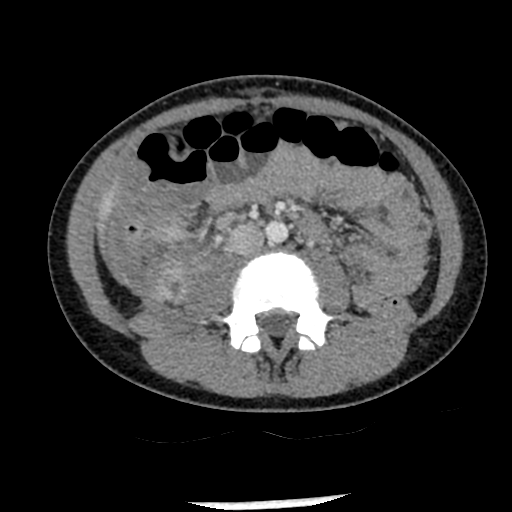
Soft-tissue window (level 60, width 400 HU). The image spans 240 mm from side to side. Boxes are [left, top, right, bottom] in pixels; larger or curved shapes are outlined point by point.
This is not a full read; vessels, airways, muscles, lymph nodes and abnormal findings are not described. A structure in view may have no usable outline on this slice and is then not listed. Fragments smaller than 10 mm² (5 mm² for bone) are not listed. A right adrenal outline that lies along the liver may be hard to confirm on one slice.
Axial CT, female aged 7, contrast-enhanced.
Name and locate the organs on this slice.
[{"structure": "liver", "location": ["outline 115,175 118,177 119,181 116,196 103,225 101,237 98,242 96,241 95,234 100,203 112,178"]},
{"structure": "large bowel", "location": ["outline 261,105 302,108 356,123 391,148 401,165 396,171 386,172 377,166 346,166 322,161 304,145 291,146 283,141 268,119 252,124 239,135 224,132 206,149 210,190 186,225 182,252 183,300 175,306 163,306 134,296 108,271 101,251 104,228 119,191 121,160 127,145 146,130 174,129 196,116", "outline 393,295 401,295 406,298 411,304 412,309 407,312 387,318 376,318 370,315 368,308 371,304 378,300"]},
{"structure": "small bowel", "location": ["outline 263,120 272,124 287,146 303,146 321,162 352,168 377,167 386,174 400,172 407,176 419,195 419,211 428,216 433,229 431,264 415,292 408,297 401,293 385,295 361,311 356,309 346,267 334,254 297,229 292,219 298,213 315,212 323,217 341,241 362,239 367,234 363,226 338,207 288,198 237,203 215,216 206,211 205,199 212,189 208,149 223,134 238,137"]},
{"structure": "bone", "location": ["outline 278,252 294,255 310,270 317,286 316,301 319,308 331,317 325,324 324,342 319,346 296,330 298,312 274,307 254,315 259,348 253,352 244,351 240,346 235,348 231,344 230,326 224,318 232,312 234,289 241,271 255,258", "[298, 336, 314, 349]"]},
{"structure": "body surface (skin)", "location": ["outline 246,74 322,80 376,102 434,144 458,171 475,200 487,248 485,284 475,316 460,341 442,360 412,381 380,397 337,409 283,413 229,411 172,399 124,379 99,362 78,339 59,305 48,266 48,230 58,195 84,154 121,121 170,92 211,79"]}]